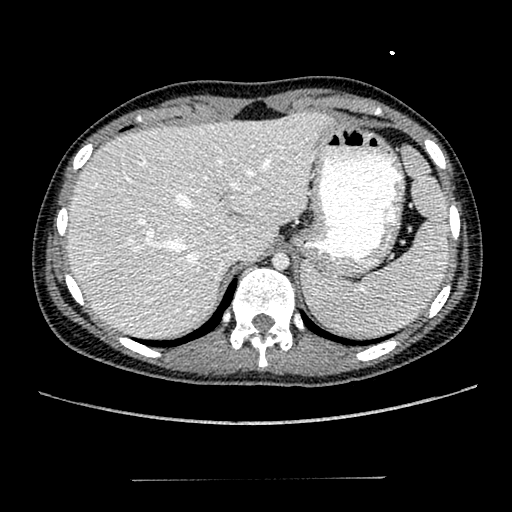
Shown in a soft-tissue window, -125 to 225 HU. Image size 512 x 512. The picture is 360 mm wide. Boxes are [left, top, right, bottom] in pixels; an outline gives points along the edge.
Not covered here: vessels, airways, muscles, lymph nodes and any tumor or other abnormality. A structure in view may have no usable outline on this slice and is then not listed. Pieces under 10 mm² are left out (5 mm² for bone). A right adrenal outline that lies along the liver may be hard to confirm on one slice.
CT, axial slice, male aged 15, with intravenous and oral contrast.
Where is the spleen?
Outline 403,145 412,147 424,158 445,198 448,253 443,281 429,304 401,327 374,337 338,334 323,326 310,311 302,291 300,262 307,262 333,279 357,281 391,263 411,246 426,217 419,212 413,200 413,180 404,165.
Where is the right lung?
Outline 231,284 234,285 233,293 229,304 221,313 221,317 218,323 212,329 202,335 191,339 185,339 187,336 203,326 213,316.
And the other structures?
Liver: outline 299,112 322,113 336,119 320,132 313,144 305,206 296,217 278,227 262,256 235,263 226,271 207,318 193,331 166,339 130,335 103,320 84,296 70,266 67,245 72,193 82,169 94,152 113,138 141,129 218,121 270,120
Spinal canal: [252, 314, 274, 333]
Stomach: outline 335,124 365,128 382,137 397,154 404,176 403,210 393,247 383,261 355,278 332,275 286,249 287,242 312,222 314,151 323,132
Left lung: [305, 319, 325, 335]
Skeleton: [57, 209, 67, 234]; outline 67,275 69,275 77,284 81,292 83,300 82,304 75,299 69,290 66,283; outline 89,144 92,148 90,156 80,167 75,168 73,164 74,158 84,146; outline 121,338 130,339 159,353 159,355 155,357 149,357 138,353 126,347 120,341; outline 262,268 274,271 287,279 293,289 292,313 299,314 303,325 303,329 299,329 293,323 294,316 290,316 288,329 292,340 291,346 284,350 280,346 280,340 267,346 264,352 267,365 264,366 259,365 260,351 252,340 258,337 260,342 264,343 268,336 273,340 277,337 269,330 275,323 270,315 261,312 251,319 257,332 245,335 237,349 232,346 230,340 237,325 233,301 240,283 250,272; outline 387,341 394,341 396,344 387,353 368,360 361,360 358,358 357,355 360,352 372,346; outline 426,140 432,141 439,148 444,157 444,167 440,167 431,157 425,146; outline 446,286 449,287 449,293 446,300 439,310 431,317 429,314 431,304 438,294; [449, 206, 459, 237]
Outer skin contour: outline 301,76 340,76 375,86 420,114 453,149 475,200 483,254 477,300 463,328 438,349 403,367 370,379 327,387 179,383 113,367 64,344 49,327 38,304 32,275 32,244 38,213 50,180 73,142 119,105 162,86 192,80 265,82